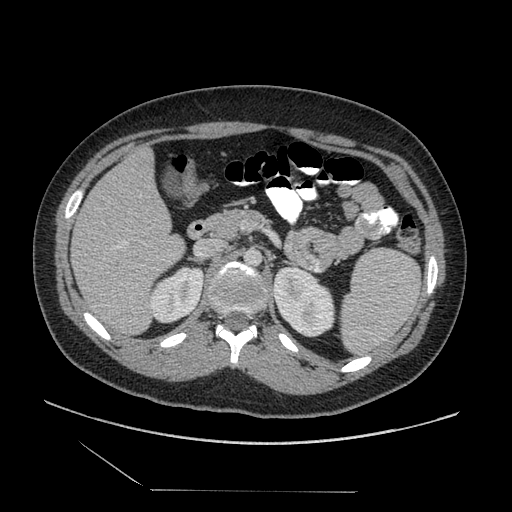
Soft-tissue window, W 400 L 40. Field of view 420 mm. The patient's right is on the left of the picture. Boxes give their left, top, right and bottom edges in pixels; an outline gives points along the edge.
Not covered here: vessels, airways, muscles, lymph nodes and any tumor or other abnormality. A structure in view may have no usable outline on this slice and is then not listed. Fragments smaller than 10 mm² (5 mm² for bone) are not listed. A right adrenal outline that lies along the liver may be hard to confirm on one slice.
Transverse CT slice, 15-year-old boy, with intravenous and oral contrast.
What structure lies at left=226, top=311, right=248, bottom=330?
Spinal canal.
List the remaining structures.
Liver: outline (142, 146) (152, 149) (155, 186) (171, 218) (170, 232) (181, 238) (184, 250) (151, 285) (149, 326) (135, 335) (124, 335) (102, 322) (82, 296) (72, 266) (71, 239) (78, 214) (95, 185); about 91.2 cm² on this slice
Right kidney: left=151, top=266, right=202, bottom=322; about 14.5 cm² on this slice
Gallbladder: left=163, top=166, right=182, bottom=199; about 3.3 cm² on this slice
Large intestine: outline (182, 152) (189, 152) (193, 155) (197, 176) (203, 180) (207, 180) (212, 187) (191, 207) (184, 207) (180, 204) (185, 192) (185, 179) (183, 175) (169, 162) (169, 158) (172, 155); left=396, top=210, right=420, bottom=255; about 13.4 cm² on this slice
Duodenum: left=186, top=219, right=207, bottom=239; about 2.3 cm² on this slice
Right adrenal gland: left=187, top=255, right=202, bottom=262
Pancreas: outline (236, 210) (252, 210) (261, 214) (264, 219) (260, 221) (253, 217) (243, 218) (238, 223) (237, 232) (235, 236) (232, 238) (217, 235) (208, 226) (207, 221) (211, 216); about 6.1 cm² on this slice
Small intestine: outline (296, 139) (329, 156) (351, 155) (362, 159) (366, 166) (365, 179) (376, 185) (385, 202) (397, 212) (395, 227) (386, 236) (366, 241) (357, 253) (334, 260) (318, 273) (294, 264) (286, 256) (283, 248) (287, 225) (264, 186) (261, 183) (236, 186) (221, 175) (228, 160) (257, 148) (273, 152) (278, 144) (289, 144); about 87.0 cm² on this slice
Left kidney: outline (287, 266) (307, 272) (329, 292) (334, 310) (333, 322) (320, 333) (315, 335) (302, 334) (280, 313) (274, 295) (274, 281) (277, 272); about 20.6 cm² on this slice
Spleen: outline (377, 247) (394, 248) (418, 263) (421, 269) (419, 296) (408, 318) (392, 336) (367, 352) (353, 354) (342, 344) (340, 308) (350, 291) (357, 260); about 43.1 cm² on this slice
Skeleton: outline (78, 191) (81, 193) (81, 197) (77, 207) (73, 214) (69, 218) (66, 218) (65, 211) (68, 200) (67, 198); outline (85, 313) (90, 314) (102, 325) (109, 335) (108, 339) (102, 337) (87, 323) (84, 317); outline (179, 333) (185, 334) (185, 337) (179, 343) (168, 347) (163, 347) (160, 344) (166, 338); outline (219, 325) (235, 336) (251, 326) (255, 326) (256, 334) (240, 348) (237, 360) (235, 362) (230, 360) (232, 351) (229, 343) (216, 333) (216, 329); outline (234, 261) (250, 268) (253, 271) (254, 275) (247, 274) (244, 270) (242, 270) (239, 267) (228, 267) (223, 273) (220, 273) (220, 271) (228, 263); outline (281, 333) (286, 335) (290, 339) (297, 348) (297, 351) (292, 351) (288, 349) (281, 342) (279, 338) (279, 335); left=342, top=357, right=370, bottom=371; left=427, top=257, right=437, bottom=293
Outer skin contour: outline (237, 84) (314, 90) (352, 100) (386, 114) (422, 142) (455, 201) (465, 238) (467, 265) (461, 304) (445, 343) (428, 367) (410, 383) (347, 413) (280, 421) (196, 411) (182, 406) (165, 407) (133, 397) (97, 381) (70, 362) (54, 341) (42, 314) (32, 268) (34, 228) (46, 189) (68, 155) (102, 124) (134, 106) (187, 90)